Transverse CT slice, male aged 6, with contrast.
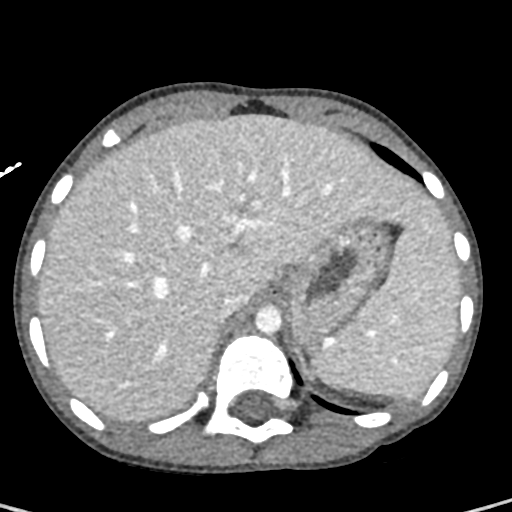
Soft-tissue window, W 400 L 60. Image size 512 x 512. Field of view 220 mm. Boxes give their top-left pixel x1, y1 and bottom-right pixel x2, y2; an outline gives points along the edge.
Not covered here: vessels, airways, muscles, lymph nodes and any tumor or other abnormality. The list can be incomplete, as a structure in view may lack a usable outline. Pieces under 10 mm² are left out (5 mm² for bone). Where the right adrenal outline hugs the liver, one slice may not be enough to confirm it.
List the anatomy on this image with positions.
Spinal canal: x1=233 y1=390 x2=274 y2=424. The left lung is at outline [376, 147, 382, 148, 394, 154, 400, 160, 402, 160, 413, 171, 414, 174, 407, 173, 394, 164, 387, 161, 375, 149]. Liver at outline [239, 115, 274, 117, 329, 130, 346, 138, 382, 167, 421, 191, 438, 209, 449, 231, 459, 278, 458, 305, 440, 260, 420, 233, 388, 220, 351, 219, 301, 257, 278, 269, 259, 290, 248, 294, 228, 294, 221, 299, 221, 322, 213, 352, 197, 385, 179, 408, 142, 421, 125, 421, 107, 415, 84, 402, 66, 386, 53, 362, 44, 334, 40, 288, 46, 247, 54, 222, 79, 182, 114, 152, 178, 124]; 125.3 cm². Spleen: outline [407, 231, 418, 234, 431, 248, 451, 292, 455, 325, 445, 361, 423, 391, 407, 400, 359, 393, 323, 380, 314, 370, 307, 349, 311, 346, 329, 347, 343, 327, 381, 287, 388, 274, 396, 242]; 26.3 cm². Stomach: outline [359, 220, 375, 222, 389, 233, 391, 252, 385, 270, 352, 313, 335, 329, 314, 341, 299, 341, 293, 333, 289, 299, 281, 286, 282, 279, 338, 229]; 15.2 cm². The left adrenal gland is at outline [294, 346, 299, 347, 304, 360, 314, 377, 312, 381, 308, 379, 293, 349]. The bones are at x1=29 y1=317 x2=48 y2=366; x1=30 y1=240 x2=45 y2=275; x1=51 y1=175 x2=72 y2=203; x1=70 y1=399 x2=103 y2=429; x1=103 y1=130 x2=119 y2=146; outline [200, 392, 203, 392, 206, 395, 208, 399, 207, 405, 202, 406, 188, 419, 169, 431, 163, 433, 156, 433, 150, 430, 149, 426, 151, 424, 187, 411, 197, 401, 198, 394]; outline [243, 336, 265, 338, 279, 349, 286, 361, 291, 385, 284, 398, 263, 389, 245, 389, 228, 403, 226, 412, 230, 417, 255, 428, 272, 418, 282, 420, 292, 427, 289, 433, 274, 434, 254, 442, 235, 434, 206, 431, 216, 408, 216, 379, 220, 361, 226, 348]; x1=354 y1=412 x2=389 y2=427; x1=422 y1=371 x2=447 y2=405; x1=423 y1=172 x2=443 y2=198; x1=454 y1=232 x2=469 y2=260; x1=460 y1=296 x2=473 y2=331. Skin surface: outline [185, 82, 222, 82, 258, 88, 315, 88, 354, 97, 391, 119, 445, 177, 465, 211, 477, 242, 483, 295, 480, 324, 466, 371, 449, 402, 430, 421, 367, 457, 338, 469, 200, 476, 151, 471, 108, 459, 73, 434, 47, 405, 24, 361, 13, 313, 14, 271, 28, 218, 52, 174, 101, 119, 138, 94].